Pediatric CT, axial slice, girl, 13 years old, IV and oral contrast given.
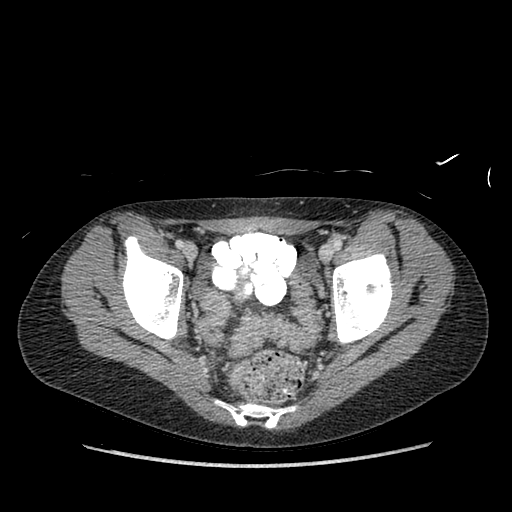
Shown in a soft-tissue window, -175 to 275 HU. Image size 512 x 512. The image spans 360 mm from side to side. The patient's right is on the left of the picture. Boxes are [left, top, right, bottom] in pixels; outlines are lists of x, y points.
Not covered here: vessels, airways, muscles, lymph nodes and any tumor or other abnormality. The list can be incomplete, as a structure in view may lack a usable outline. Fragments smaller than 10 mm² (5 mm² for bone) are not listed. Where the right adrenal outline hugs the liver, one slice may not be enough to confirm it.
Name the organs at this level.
Large intestine, small intestine, rectum and uterus and cervix.
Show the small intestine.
Outline 251,232 279,236 296,251 296,262 286,279 285,292 274,304 262,303 254,295 249,295 240,282 236,281 228,289 218,287 212,279 217,267 212,256 213,246 217,242.
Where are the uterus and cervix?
Outline 236,284 241,285 245,291 243,301 240,305 235,303 233,299 233,289.
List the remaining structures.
Large intestine: outline 203,285 209,286 223,294 230,302 230,312 221,329 223,334 223,342 218,346 207,345 198,331 197,322 204,313 199,306 197,292 198,289; outline 304,258 308,259 307,273 321,324 321,335 318,340 301,351 287,349 275,341 268,340 243,356 230,358 227,354 227,345 244,314 257,311 271,312 295,322 291,313 290,278
Rectum: outline 263,350 286,352 302,361 305,379 301,389 291,398 274,403 258,402 239,395 231,387 228,380 228,372 231,367 244,358
Bones: outline 130,236 137,239 140,248 147,256 178,269 183,276 177,330 171,338 162,338 143,328 135,320 127,304 122,282 127,261 125,241; outline 216,400 225,403 229,407 238,407 241,405 251,403 258,406 265,406 275,410 286,409 291,406 294,406 295,409 293,411 287,411 281,414 275,426 270,428 265,425 265,423 269,419 267,415 262,415 259,417 255,417 252,415 244,415 243,418 246,421 246,423 245,425 239,425 236,423 231,413 225,407 215,403; outline 374,254 381,254 384,257 390,272 392,296 387,313 384,320 372,332 359,339 341,342 337,336 333,305 333,271 354,259
Skin surface: outline 276,196 329,196 389,202 418,212 444,231 471,264 487,303 487,340 472,372 456,386 419,407 366,431 317,445 263,451 196,441 150,427 50,387 30,371 18,344 20,308 44,264 87,222 112,208 135,202